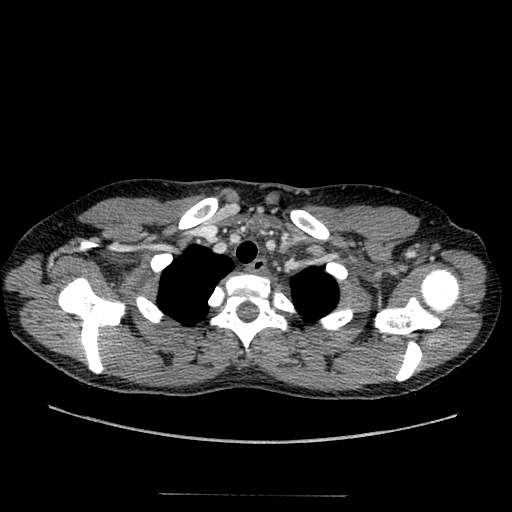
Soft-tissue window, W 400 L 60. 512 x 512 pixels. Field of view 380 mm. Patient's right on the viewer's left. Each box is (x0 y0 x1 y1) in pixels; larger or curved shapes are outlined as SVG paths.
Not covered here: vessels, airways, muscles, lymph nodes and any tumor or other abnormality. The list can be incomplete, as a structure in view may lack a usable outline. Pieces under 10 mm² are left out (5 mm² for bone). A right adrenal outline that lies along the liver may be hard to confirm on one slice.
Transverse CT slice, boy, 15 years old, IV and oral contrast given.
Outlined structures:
| Structure | Location |
|---|---|
| Right lung | outline M191 246H200L214 254L226 256L232 262L233 267L215 284L205 302L207 305L205 314L198 321L187 325L160 308L158 295L164 271Z |
| Spinal canal | (236 301 259 322) |
| Esophagus | (244 257 266 273) |
| Left lung | (290 267 337 320) |
| Bones | outline M78 278L85 279L98 297L107 301L121 303L124 306V312L116 325L98 327V355L103 368L100 372L90 369L81 343V325L83 320L75 313L64 311L58 302L61 292Z; outline M138 297H144L149 300L159 310L162 315L157 322L150 321L139 310L136 302Z; (150 253 172 272); outline M206 198H214L217 201V208L214 214L209 219H207L206 222L194 224L187 228L181 229L179 227V222L182 216L192 206Z; (208 287 223 306); outline M241 275L258 276L269 281V292L265 299L268 301L269 307L276 314L282 316L286 323L285 329L271 326L261 329L253 336L247 347L233 330L227 327H220L211 322L222 311L226 301L231 297L226 288L227 281L234 276Z with a hole M242 301H252L259 308V314L252 322L244 323L236 315V306Z; (274 293 293 311); outline M294 210H303L313 216L326 227L329 233L328 236L325 239H319L299 228L292 221L290 216L292 211Z; (321 309 352 329); (326 262 347 279); outline M412 297L416 299L419 305L425 311L439 320L440 323L437 326L434 328H418L407 334L383 332L376 326L375 318L381 311L387 309L403 308Z; outline M411 341L419 347L422 356L412 373L407 378L403 380H398L396 376L403 363L404 355L408 344Z; (421 270 458 311) |
| Skin surface | outline M143 178L185 183L232 179L302 188L367 184L415 196L440 209L482 241L497 274L501 293L493 329L483 345L448 375L399 397L330 401L252 387L166 397L113 393L78 383L40 360L15 336L2 297L1 266L23 235L44 218L98 188Z |